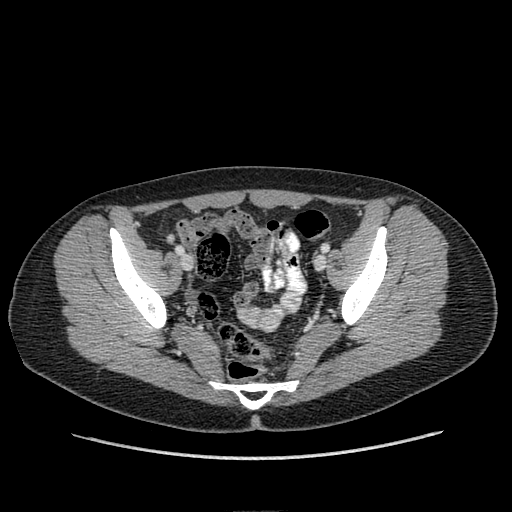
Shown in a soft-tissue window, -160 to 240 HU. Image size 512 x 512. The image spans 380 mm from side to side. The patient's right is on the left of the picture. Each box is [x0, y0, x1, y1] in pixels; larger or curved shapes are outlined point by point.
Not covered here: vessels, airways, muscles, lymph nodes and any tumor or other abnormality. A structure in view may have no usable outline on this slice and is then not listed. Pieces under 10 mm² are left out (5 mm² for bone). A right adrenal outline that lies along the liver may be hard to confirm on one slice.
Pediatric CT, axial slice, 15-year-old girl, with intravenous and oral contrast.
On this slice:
Small intestine: outline 230,208 247,212 259,227 270,218 282,220 300,240 299,264 307,288 301,306 287,314 275,331 263,331 245,324 234,309 235,294 249,279 259,283 253,302 260,307 271,306 284,291 280,287 274,293 266,292 260,270 244,267 251,252 250,244 233,227 227,232 215,228 195,242 191,253 177,233 176,223 180,219 191,220 207,211 219,216
Large intestine: outline 200,289 208,289 214,294 219,303 219,315 223,320 245,330 268,345 269,356 265,371 261,375 249,380 235,380 227,376 226,359 220,347 215,339 207,331 197,326 195,322 193,302 196,292; [194, 231, 232, 283]; [293, 207, 330, 241]
Bones: outline 111,228 115,229 120,235 138,275 150,285 151,288 156,289 155,291 163,302 166,319 163,325 158,328 148,327 151,324 146,321 136,308 116,277 112,260 112,242 109,234; outline 291,381 298,382 294,390 288,391 285,389 280,389 275,391 268,401 254,409 244,405 240,401 239,396 232,390 223,388 216,389 210,383 218,382 221,384 243,385 250,383 276,384 with a hole 241,389 245,389 248,391 257,391 264,389 267,391 267,393 261,399 251,401 240,393 239,391; outline 381,227 386,229 384,247 387,261 384,277 364,312 358,319 349,324 344,319 341,312 343,297 353,281 357,278 356,276 359,275 365,267 377,231
Skin surface: outline 226,166 286,166 370,176 414,190 442,208 476,243 493,278 497,317 493,336 484,352 452,377 383,411 332,427 285,432 200,433 146,423 95,405 32,371 16,344 9,308 16,276 41,235 76,205 102,192 173,174